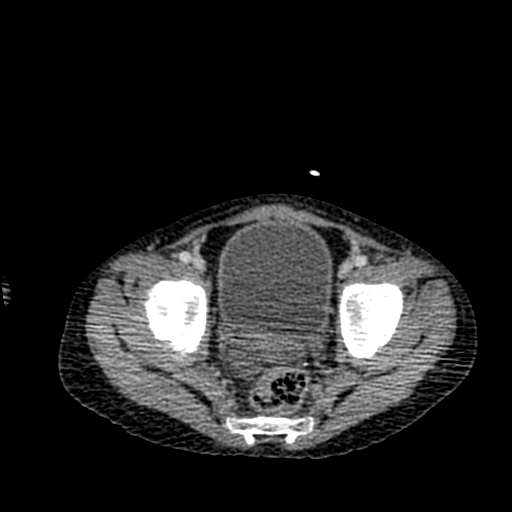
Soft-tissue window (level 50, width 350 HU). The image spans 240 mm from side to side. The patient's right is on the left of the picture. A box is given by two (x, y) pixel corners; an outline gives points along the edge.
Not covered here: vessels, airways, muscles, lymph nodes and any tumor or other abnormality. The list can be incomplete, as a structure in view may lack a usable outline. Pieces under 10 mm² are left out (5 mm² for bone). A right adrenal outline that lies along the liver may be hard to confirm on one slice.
CT, axial slice, boy aged 5, IV and oral contrast given.
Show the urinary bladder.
Outline (263, 222) (292, 222) (305, 226) (327, 248) (330, 258) (327, 312) (323, 327) (314, 336) (304, 339) (255, 336) (230, 328) (222, 318) (219, 270) (224, 250) (239, 231).
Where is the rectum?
Outline (274, 365) (300, 366) (305, 368) (309, 374) (310, 382) (307, 394) (299, 410) (293, 414) (282, 416) (268, 415) (258, 411) (250, 403) (250, 390) (257, 376) (264, 369).
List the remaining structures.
Bones: outline (181, 280) (190, 281) (204, 291) (206, 306) (205, 326) (199, 343) (193, 351) (183, 353) (181, 350) (174, 349) (168, 339) (158, 339) (154, 335) (149, 326) (150, 322) (144, 303) (148, 292) (161, 281) (178, 282); (226, 417)-(312, 443); outline (384, 283) (397, 286) (402, 296) (401, 313) (395, 330) (371, 356) (356, 357) (350, 353) (341, 332) (340, 304) (343, 291) (353, 284)
Skin surface: outline (263, 193) (299, 194) (335, 204) (401, 234) (438, 259) (465, 290) (476, 321) (475, 359) (461, 384) (401, 431) (356, 451) (314, 459) (208, 455) (173, 449) (127, 432) (74, 399) (60, 377) (58, 354) (70, 303) (88, 274) (113, 253) (153, 230) (213, 204)